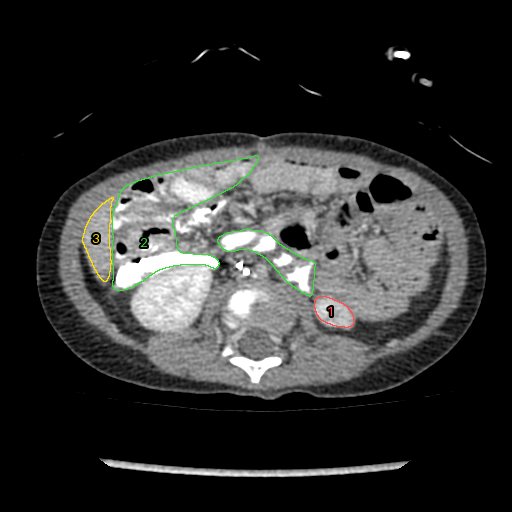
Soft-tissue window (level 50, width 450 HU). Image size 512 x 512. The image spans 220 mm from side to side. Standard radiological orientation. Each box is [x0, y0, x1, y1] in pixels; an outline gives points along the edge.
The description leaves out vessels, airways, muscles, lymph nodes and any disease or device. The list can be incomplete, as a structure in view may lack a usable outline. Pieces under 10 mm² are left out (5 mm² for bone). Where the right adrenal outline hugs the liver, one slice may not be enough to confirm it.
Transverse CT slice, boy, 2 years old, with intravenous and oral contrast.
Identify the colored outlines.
1: left kidney
2: large bowel
3: liver
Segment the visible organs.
| Organ or tissue | Where |
|---|---|
| Liver | [82, 197, 113, 281] |
| Large bowel | outline 254,155 258,156 255,165 236,185 173,218 177,248 184,253 215,257 219,262 216,268 204,264 174,265 156,271 127,289 117,290 112,286 112,213 124,186 167,172; outline 242,229 266,232 286,248 306,259 312,260 315,263 312,294 310,296 306,295 292,286 264,257 254,251 248,249 226,251 217,242 219,236 |
| Right kidney | outline 181,267 202,267 210,271 210,282 205,298 193,319 183,328 171,332 153,329 136,315 132,300 150,278 166,270 |
| Small bowel | outline 270,156 389,170 410,181 424,195 437,220 440,245 427,284 404,311 381,320 359,317 343,299 318,290 319,263 316,259 288,247 264,227 245,224 227,228 220,231 205,249 181,245 176,220 245,182 259,162 |
| Left kidney | [314, 296, 354, 327] |
| Bone | [224, 350, 230, 355]; outline 253,289 261,291 265,295 260,295 250,304 249,312 245,317 241,317 233,313 228,307 231,297 239,290; outline 236,356 244,357 254,361 260,361 267,357 278,357 281,361 278,365 269,367 260,376 259,380 256,383 251,380 250,376 245,370 233,364 230,361 231,358 |
| Body surface (skin) | outline 218,132 313,132 361,138 410,156 450,182 471,206 486,254 481,300 473,320 458,342 427,369 397,387 373,395 341,399 294,395 266,400 222,394 164,392 106,375 78,357 51,325 38,292 37,250 52,208 74,183 126,152 161,140 |